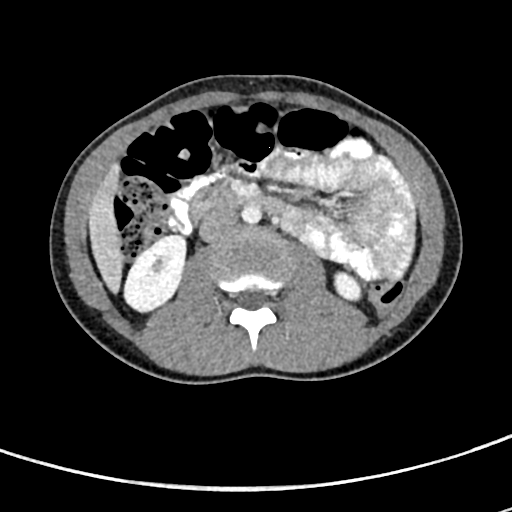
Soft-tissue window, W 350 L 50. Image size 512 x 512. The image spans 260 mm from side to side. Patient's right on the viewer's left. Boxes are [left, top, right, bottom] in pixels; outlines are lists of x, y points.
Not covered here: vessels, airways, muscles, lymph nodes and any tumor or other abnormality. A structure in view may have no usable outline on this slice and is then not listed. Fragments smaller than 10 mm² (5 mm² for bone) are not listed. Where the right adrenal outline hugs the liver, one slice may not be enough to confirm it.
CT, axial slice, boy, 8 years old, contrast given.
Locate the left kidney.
Outline 338,271 342,271 349,274 358,282 361,289 361,298 359,300 351,301 344,299 337,294 334,288 333,277 335,273; about 1.7 cm² on this slice.
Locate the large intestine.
Outline 257,101 332,112 365,133 362,136 348,135 320,151 278,142 259,162 246,161 228,150 218,149 209,171 185,180 167,198 166,232 132,261 125,261 113,206 121,174 121,158 131,142 160,121 180,112; outline 396,280 400,280 404,283 404,289 401,297 395,308 388,315 380,316 376,313 374,305 368,297 368,288 374,282 392,282; about 41.9 cm² on this slice.
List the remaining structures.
- Spinal canal: outline 249,290 258,291 263,296 262,305 255,310 247,309 240,305 238,302 239,295
- Liver: outline 114,164 117,164 119,176 112,200 112,216 121,257 120,280 115,292 108,287 96,262 89,224 89,211 92,200 103,177; about 6.9 cm² on this slice
- Duodenum: outline 207,186 220,186 228,188 237,195 241,196 244,201 238,208 211,209 205,215 200,224 195,226 192,224 189,217 189,203 199,189; outline 259,196 270,196 281,199 285,203 284,210 276,215 269,215 265,213 262,207 258,203 254,202 254,199; about 4.5 cm² on this slice
- Small intestine: outline 348,137 365,139 375,152 391,159 411,193 415,210 414,244 400,277 367,283 347,264 322,257 280,226 280,219 289,205 323,212 337,220 355,217 365,205 364,196 357,191 324,191 290,182 237,176 229,185 204,184 192,194 187,205 188,221 193,228 191,234 185,235 170,228 169,199 186,182 235,161 259,164 279,145 317,153 334,148; about 39.5 cm² on this slice
- Right kidney: outline 167,235 180,235 185,240 185,257 179,282 172,296 164,304 151,311 138,310 129,305 124,296 128,273 142,253; about 8.6 cm² on this slice
- Skeleton: outline 244,276 259,276 278,285 273,288 265,288 253,284 236,291 229,291 221,286 223,282 233,282; outline 237,308 242,308 248,311 255,311 261,308 267,308 275,317 275,320 273,322 264,325 259,330 257,340 254,345 250,340 248,331 242,325 233,323 230,320 233,311
- Outer skin contour: outline 225,74 297,75 335,86 407,128 426,146 443,171 455,198 461,225 461,261 457,277 430,322 405,346 379,363 342,377 314,381 268,377 210,384 167,381 135,369 110,354 81,328 64,305 52,275 49,236 56,196 72,163 105,129 154,98 192,80